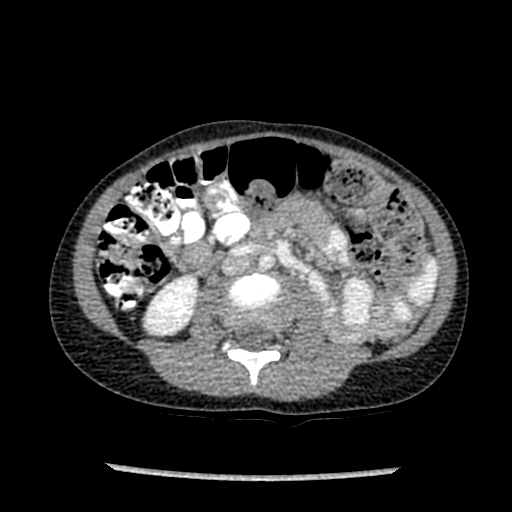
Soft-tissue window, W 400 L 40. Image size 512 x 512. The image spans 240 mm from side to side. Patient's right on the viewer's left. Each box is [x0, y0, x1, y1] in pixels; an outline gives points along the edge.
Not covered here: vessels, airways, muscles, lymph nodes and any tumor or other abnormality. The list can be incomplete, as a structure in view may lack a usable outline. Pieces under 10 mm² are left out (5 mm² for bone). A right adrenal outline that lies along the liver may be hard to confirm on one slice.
Pediatric CT, axial slice, 3-year-old girl, IV and oral contrast given.
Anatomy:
Large intestine: outline 166,157 171,160 171,173 175,180 171,191 179,219 175,229 161,235 159,241 171,272 136,305 132,318 127,319 112,308 99,283 94,259 96,235 109,208 146,169; outline 254,134 278,134 313,144 334,157 357,160 395,182 421,214 426,239 422,257 410,271 379,281 350,256 348,234 355,220 353,213 296,188 271,208 260,209 240,199 227,179 227,151 234,139; [403, 303, 426, 335]
Right kidney: [143, 275, 197, 334]
Small intestine: outline 223,142 226,143 223,178 237,202 268,212 276,210 294,193 300,192 345,216 352,216 353,220 345,232 347,254 351,262 377,285 417,272 430,250 436,263 436,286 432,299 428,302 412,301 408,305 410,319 395,336 340,343 327,338 324,309 313,287 299,272 284,265 268,251 224,255 208,271 181,269 163,242 165,237 179,229 182,222 174,161 195,150
Bones: outline 230,349 242,349 249,352 275,350 280,355 278,359 265,363 259,369 256,376 256,383 253,384 250,379 249,370 241,362 231,359 228,355 228,350; [231, 273, 278, 304]
Skin surface: outline 226,120 310,125 345,133 399,162 442,202 463,243 469,287 457,347 443,372 424,391 384,407 315,415 190,411 147,405 122,397 91,380 68,358 52,326 49,286 56,251 76,209 102,178 143,150 187,128